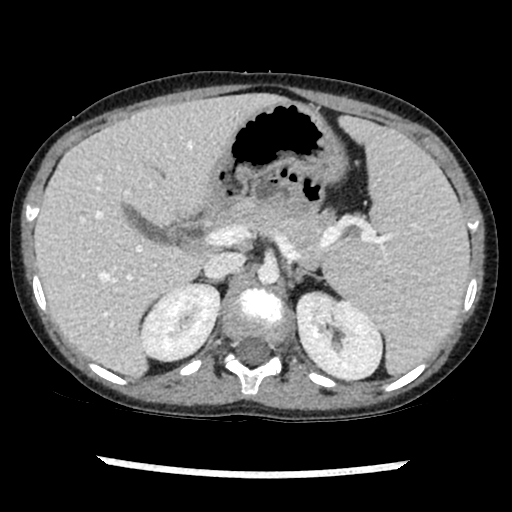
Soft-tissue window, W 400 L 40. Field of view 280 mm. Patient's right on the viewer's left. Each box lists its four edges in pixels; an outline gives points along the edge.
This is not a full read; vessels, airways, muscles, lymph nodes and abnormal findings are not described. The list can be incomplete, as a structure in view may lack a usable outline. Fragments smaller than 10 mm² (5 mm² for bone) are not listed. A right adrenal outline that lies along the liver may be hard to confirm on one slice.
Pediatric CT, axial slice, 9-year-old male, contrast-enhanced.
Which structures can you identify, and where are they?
| Label | Position |
|---|---|
| Liver | outline (240, 94) (277, 94) (284, 99) (255, 111) (234, 129) (202, 199) (180, 211) (165, 225) (154, 221) (133, 201) (119, 202) (127, 223) (141, 238) (192, 255) (199, 264) (199, 270) (193, 279) (167, 290) (143, 314) (137, 339) (147, 368) (140, 376) (100, 365) (79, 350) (58, 325) (38, 268) (36, 223) (47, 187) (60, 160) (78, 143) (134, 114) (183, 102) |
| Gallbladder | outline (122, 202) (128, 202) (132, 204) (149, 220) (167, 232) (176, 236) (179, 239) (179, 243) (176, 246) (171, 247) (151, 241) (139, 234) (131, 225) (124, 214) (121, 207) |
| Right kidney | outline (185, 284) (206, 284) (217, 290) (220, 301) (212, 329) (201, 346) (188, 356) (171, 362) (154, 359) (148, 356) (140, 345) (142, 322) (161, 297) |
| Duodenum | outline (200, 202) (202, 202) (208, 210) (214, 213) (211, 229) (204, 236) (205, 242) (213, 250) (213, 254) (207, 261) (204, 262) (200, 261) (194, 254) (181, 248) (180, 237) (170, 231) (167, 227) (181, 212) |
| Stomach | outline (285, 101) (299, 102) (320, 115) (347, 159) (342, 176) (334, 181) (325, 180) (295, 163) (281, 163) (249, 179) (245, 184) (245, 194) (234, 203) (210, 209) (204, 199) (235, 130) (254, 113) |
| Pancreas | outline (245, 199) (266, 204) (289, 218) (314, 216) (324, 208) (332, 209) (334, 221) (318, 238) (319, 246) (325, 250) (317, 269) (312, 271) (302, 267) (296, 260) (300, 253) (275, 227) (271, 230) (270, 236) (266, 238) (239, 222) (216, 225) (216, 214) (220, 210) |
| Vertebral canal | outline (254, 336) (262, 338) (267, 342) (270, 348) (270, 354) (268, 358) (261, 363) (256, 365) (248, 365) (239, 358) (236, 347) (237, 344) (243, 339) |
| Small bowel | outline (284, 164) (297, 166) (310, 176) (325, 182) (327, 194) (317, 212) (303, 216) (288, 216) (272, 205) (252, 196) (250, 192) (251, 182) |
| Left kidney | outline (311, 291) (322, 291) (336, 300) (347, 301) (377, 327) (382, 338) (382, 349) (379, 363) (369, 376) (356, 381) (340, 379) (323, 370) (305, 351) (298, 332) (296, 304) (303, 294) |
| Spleen | outline (342, 115) (358, 116) (393, 128) (425, 150) (449, 182) (467, 228) (469, 279) (457, 317) (437, 349) (419, 365) (399, 375) (391, 374) (386, 368) (386, 340) (382, 330) (364, 311) (339, 294) (322, 271) (324, 254) (336, 240) (353, 237) (377, 244) (382, 238) (369, 216) (372, 201) (367, 152) (339, 124) (338, 118) |
| Bone | left=26, top=206, right=38, bottom=219; left=33, top=277, right=45, bottom=309; left=90, top=364, right=124, bottom=383; left=180, top=360, right=200, bottom=375; outline (230, 355) (233, 356) (236, 360) (249, 370) (254, 370) (265, 365) (271, 359) (277, 358) (280, 363) (280, 369) (272, 375) (265, 376) (259, 383) (255, 393) (245, 393) (242, 390) (242, 383) (238, 375) (227, 368) (226, 366) (226, 359); outline (255, 288) (258, 290) (263, 289) (267, 293) (272, 294) (279, 300) (281, 305) (281, 316) (279, 319) (270, 323) (259, 316) (250, 316) (242, 310) (240, 297) (245, 291) (252, 290); left=310, top=373, right=333, bottom=386; outline (421, 365) (423, 365) (423, 369) (414, 379) (395, 389) (387, 389) (387, 387) (390, 384); left=464, top=280, right=476, bottom=309; left=469, top=222, right=477, bottom=228 |
| Body surface (skin) | outline (208, 70) (304, 74) (381, 90) (412, 104) (432, 118) (467, 159) (483, 187) (495, 222) (498, 250) (495, 294) (485, 327) (473, 348) (446, 377) (422, 396) (386, 414) (340, 421) (284, 422) (244, 416) (189, 419) (153, 415) (129, 409) (92, 392) (46, 351) (32, 331) (18, 301) (12, 278) (10, 220) (18, 183) (33, 155) (64, 123) (109, 94) (165, 76) |